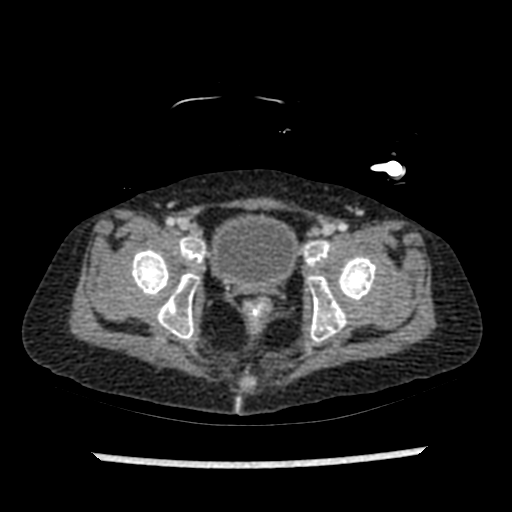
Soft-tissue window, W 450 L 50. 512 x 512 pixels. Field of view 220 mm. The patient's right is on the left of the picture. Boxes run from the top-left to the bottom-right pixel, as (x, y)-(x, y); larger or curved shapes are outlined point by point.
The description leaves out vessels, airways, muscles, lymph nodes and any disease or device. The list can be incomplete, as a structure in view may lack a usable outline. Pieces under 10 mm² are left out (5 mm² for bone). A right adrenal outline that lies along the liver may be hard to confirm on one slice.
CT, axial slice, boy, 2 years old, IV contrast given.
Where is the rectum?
Outline (262, 296) (267, 297) (271, 301) (272, 306) (262, 328) (254, 333) (250, 333) (246, 328) (246, 321) (243, 316) (243, 301) (245, 299).
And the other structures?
- Urinary bladder: outline (248, 213) (284, 222) (295, 235) (294, 268) (273, 289) (236, 287) (212, 267) (211, 251) (217, 230) (227, 219)
- Right femoral head: outline (147, 250) (159, 255) (167, 270) (167, 280) (165, 284) (159, 291) (151, 294) (144, 292) (138, 286) (133, 277) (133, 264) (135, 257) (138, 254)
- Left femoral head: outline (354, 258) (363, 258) (369, 261) (375, 267) (369, 289) (365, 294) (358, 299) (355, 299) (346, 294) (342, 290) (340, 284) (340, 277) (342, 272) (349, 261)
- Other bones: outline (189, 273) (198, 278) (199, 292) (192, 298) (190, 306) (191, 317) (193, 319) (193, 334) (188, 339) (181, 339) (169, 331) (159, 321) (158, 314) (160, 309) (176, 292) (182, 276); (180, 236)-(206, 262); (303, 241)-(329, 265); outline (316, 273) (322, 274) (325, 277) (329, 292) (343, 313) (345, 320) (345, 323) (340, 330) (332, 337) (318, 341) (312, 337) (311, 333) (314, 309) (308, 299) (308, 279)
- Outer skin contour: outline (237, 169) (277, 170) (355, 190) (387, 204) (440, 237) (461, 264) (479, 308) (481, 336) (472, 356) (459, 367) (441, 375) (383, 391) (329, 399) (265, 415) (231, 417) (170, 408) (94, 391) (53, 373) (30, 355) (23, 339) (26, 311) (56, 251) (77, 225) (142, 192) (199, 174)